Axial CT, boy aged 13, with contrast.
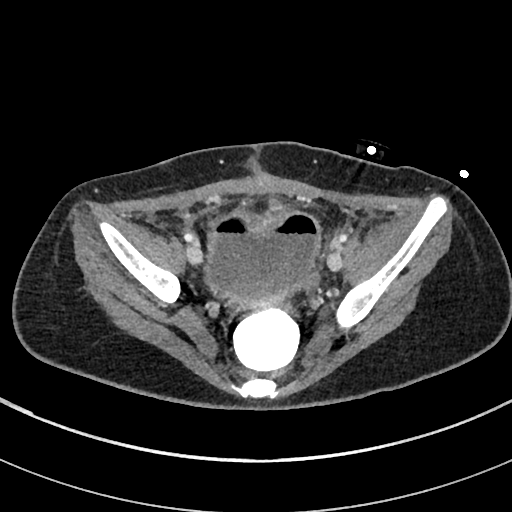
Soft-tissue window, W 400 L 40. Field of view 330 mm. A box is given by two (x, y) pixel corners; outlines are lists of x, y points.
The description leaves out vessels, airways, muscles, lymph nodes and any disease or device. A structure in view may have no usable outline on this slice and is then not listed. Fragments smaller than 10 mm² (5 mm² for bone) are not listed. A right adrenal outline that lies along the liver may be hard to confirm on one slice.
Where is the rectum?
Outline (279, 303) (286, 303) (291, 307) (298, 327) (299, 340) (295, 353) (286, 364) (278, 368) (271, 370) (250, 368) (243, 364) (236, 354) (233, 343) (234, 332) (247, 316); area 14.4 cm².
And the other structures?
Bladder: outline (290, 212) (314, 217) (321, 232) (311, 269) (295, 290) (270, 303) (252, 304) (234, 299) (208, 284) (205, 277) (208, 243) (211, 231) (220, 219) (241, 215) (256, 223) (268, 224); area 35.0 cm²
Bone: outline (103, 222) (115, 228) (146, 259) (154, 265) (172, 273) (177, 278) (180, 290) (174, 301) (166, 302) (160, 299) (117, 258) (102, 233) (100, 225); outline (253, 379) (271, 380) (275, 384) (274, 391) (277, 392) (276, 395) (274, 397) (271, 397) (269, 395) (254, 397) (248, 394) (244, 397) (232, 387) (233, 386) (236, 388) (241, 388) (245, 383); outline (435, 198) (441, 198) (444, 201) (445, 211) (369, 311) (356, 323) (343, 326) (338, 321) (337, 311) (346, 295) (357, 285) (375, 275) (398, 252) (430, 202)
Body surface (skin): outline (273, 141) (299, 142) (386, 167) (412, 167) (455, 183) (481, 212) (510, 262) (510, 327) (478, 357) (407, 387) (343, 403) (271, 412) (204, 409) (137, 395) (48, 365) (24, 347) (12, 318) (16, 280) (48, 216) (72, 189) (95, 178) (135, 170) (195, 150)